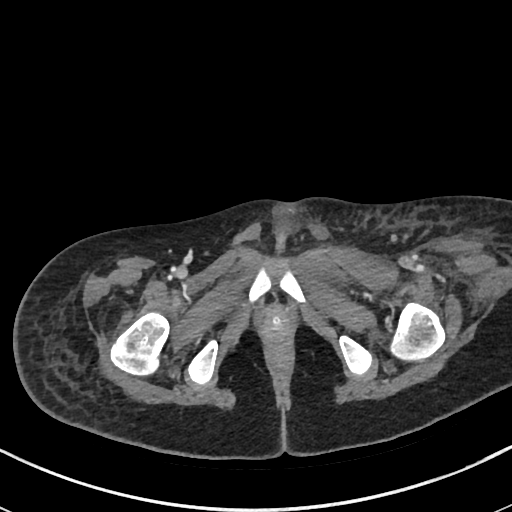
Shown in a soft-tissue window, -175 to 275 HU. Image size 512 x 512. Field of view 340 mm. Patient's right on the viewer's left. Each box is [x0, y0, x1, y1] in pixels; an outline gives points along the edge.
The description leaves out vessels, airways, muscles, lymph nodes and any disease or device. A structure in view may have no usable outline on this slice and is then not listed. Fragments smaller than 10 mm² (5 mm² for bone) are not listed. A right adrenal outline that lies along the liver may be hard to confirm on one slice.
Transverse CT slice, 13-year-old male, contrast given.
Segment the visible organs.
- Right proximal femur: [110, 313, 169, 374]
- Gonad (testis): [243, 223, 260, 240]
- Prostate: [265, 308, 289, 332]
- Left proximal femur: [391, 303, 444, 360]
- Other bones: [188, 341, 217, 383]; [250, 271, 269, 300]; outline 287,273 293,276 299,286 303,295 302,301 299,301 293,297 281,287 280,282; [340, 336, 371, 373]
- Skin surface: outline 436,196 488,196 511,201 511,387 425,429 392,441 314,457 286,455 259,461 188,459 119,443 62,423 32,400 20,380 12,345 20,302 46,264 79,240 120,228 189,220 260,199 292,201 329,197 386,204